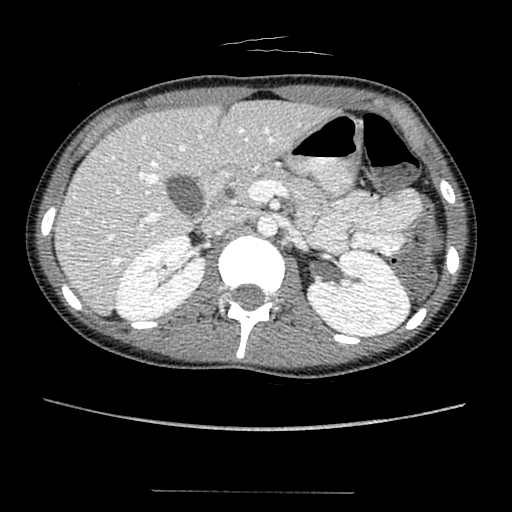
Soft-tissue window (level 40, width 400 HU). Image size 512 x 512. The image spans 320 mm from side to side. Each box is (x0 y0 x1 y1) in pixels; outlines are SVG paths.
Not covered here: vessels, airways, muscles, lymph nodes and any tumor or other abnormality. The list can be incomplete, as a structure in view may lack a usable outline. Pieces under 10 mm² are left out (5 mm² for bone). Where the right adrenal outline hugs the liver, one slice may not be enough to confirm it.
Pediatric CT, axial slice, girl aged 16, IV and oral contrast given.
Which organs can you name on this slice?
Spinal canal, liver, gallbladder, spleen, stomach, pancreas, duodenum, small intestine, large intestine, right kidney and left kidney.
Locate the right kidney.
Outline M172 236H186L190 240L189 249L182 260L184 264L199 256L204 259L203 275L198 286L183 301L162 315L140 320L122 317L116 311L115 303L126 269L146 249Z.
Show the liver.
Outline M247 100H276L337 111L303 133L271 161L223 166L202 173L171 171L163 181V193L171 208L192 227L164 237L136 254L119 277L111 312L106 316L94 312L65 276L54 245V229L60 208L85 158L104 137L139 116Z.
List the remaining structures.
- Spinal canal: (234 284 264 309)
- Gallbladder: (165 172 203 216)
- Spleen: (433 230 442 251)
- Stomach: outline M339 112H349L357 121L361 140L360 164L352 189L339 197L329 198L312 179L291 172L286 167L283 156L301 136Z
- Pancreas: outline M268 166L281 167L290 175L309 181L319 190L321 200L316 205L302 201L293 191L277 180L272 178H259L254 181L246 191V197L251 203L231 206H224L218 203V194L224 186L247 172Z
- Duodenum: outline M225 168H233L235 170L233 177L217 190L208 210L202 216H199L204 210L207 202L204 191V181L212 173Z
- Small intestine: outline M406 188L418 193L420 209L401 244L390 255L357 247L338 254L327 253L312 248L295 227V202L316 208L324 201L337 200L355 190H367L383 197Z
- Large intestine: outline M367 111L379 114L389 120L420 162L418 178L389 193H378L372 190L366 182V157L360 124L362 115Z; outline M422 196L429 198L433 206L428 254L437 278L430 294L423 301L417 303L410 298L406 288L390 265V259L404 244L407 233L420 214Z
- Left kidney: outline M352 250L371 252L380 257L407 294L410 308L406 318L387 333L355 336L340 332L317 314L307 298L306 291L310 284L321 281L338 283L343 278L338 261L343 253Z
- Bones: (41 208 55 235); (62 285 81 309); (132 321 156 328); outline M242 236H253L267 241L281 256L284 262L283 277L280 286L274 292L266 294L255 283H241L233 288L224 283L219 270V258L228 244Z; outline M231 301L235 302L246 311H253L268 302L271 303V306L268 311L269 317L265 321L260 320L254 324L248 334L244 354L240 358L236 355V353L240 344L241 325L238 320L230 318L227 315L231 307Z; (334 334 359 344); (406 309 425 329); (440 181 454 203); (446 247 458 273)
- Skin surface: outline M206 74L352 76L395 88L417 105L463 176L477 226L475 259L467 287L449 317L426 341L402 357L372 369L335 377L298 379L246 369H173L142 363L93 344L57 313L32 273L25 241L30 202L48 162L65 138L104 104L160 82Z